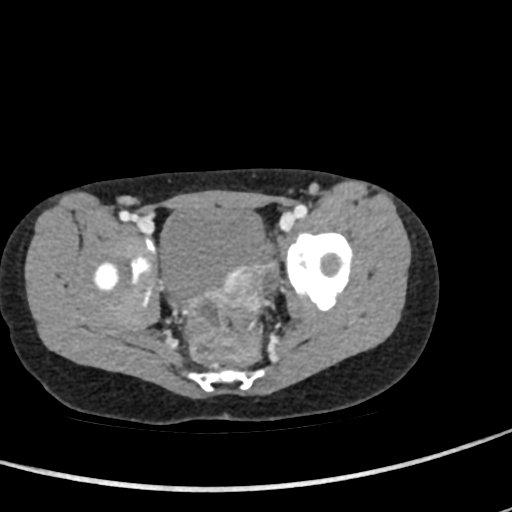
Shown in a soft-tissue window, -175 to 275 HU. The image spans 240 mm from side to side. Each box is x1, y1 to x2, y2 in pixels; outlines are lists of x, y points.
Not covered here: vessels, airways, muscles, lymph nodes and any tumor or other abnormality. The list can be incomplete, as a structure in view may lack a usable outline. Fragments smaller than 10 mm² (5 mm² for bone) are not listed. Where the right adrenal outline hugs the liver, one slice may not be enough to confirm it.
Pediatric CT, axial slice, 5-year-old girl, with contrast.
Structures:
[{"structure": "right proximal femur", "location": ["x1=94 y1=260 x2=119 y2=291"]},
{"structure": "urinary bladder", "location": ["outline [180, 209, 254, 212, 260, 218, 264, 231, 261, 260, 230, 270, 221, 287, 212, 286, 187, 299, 174, 299, 162, 275, 159, 243, 166, 221, 173, 211]"]},
{"structure": "large intestine", "location": ["outline [268, 238, 275, 246, 279, 264, 280, 284, 276, 295, 258, 319, 250, 320, 245, 333, 225, 331, 212, 340, 210, 347, 216, 360, 214, 363, 198, 363, 190, 356, 188, 343, 183, 335, 189, 314, 188, 301, 202, 297, 210, 303, 221, 303, 244, 296, 254, 282, 250, 266, 257, 266, 262, 262]"]},
{"structure": "uterus and cervix", "location": ["outline [241, 267, 247, 267, 250, 271, 252, 278, 251, 284, 244, 294, 220, 301, 210, 301, 205, 298, 204, 294, 208, 290, 212, 288, 221, 289, 225, 285, 230, 273]"]},
{"structure": "rectum", "location": ["x1=213 y1=334 x2=262 y2=368"]},
{"structure": "other bones", "location": ["x1=132 y1=258 x2=148 y2=279", "outline [227, 370, 241, 372, 249, 378, 259, 371, 262, 373, 261, 375, 256, 377, 247, 388, 243, 388, 242, 382, 239, 379, 234, 379, 230, 381, 214, 381, 211, 384, 211, 388, 209, 390, 203, 388, 191, 376, 193, 374, 215, 374]", "outline [326, 233, 339, 234, 345, 239, 351, 250, 351, 259, 347, 282, 336, 296, 332, 306, 323, 310, 306, 294, 299, 293, 291, 283, 287, 255, 289, 248, 300, 235]"]},
{"structure": "skin surface", "location": ["outline [239, 168, 309, 169, 358, 178, 389, 190, 413, 210, 431, 240, 439, 279, 435, 320, 414, 365, 391, 387, 356, 406, 322, 415, 265, 423, 207, 421, 147, 425, 87, 415, 59, 402, 25, 368, 1, 325, 1, 244, 34, 205, 69, 188, 157, 173]"]}]